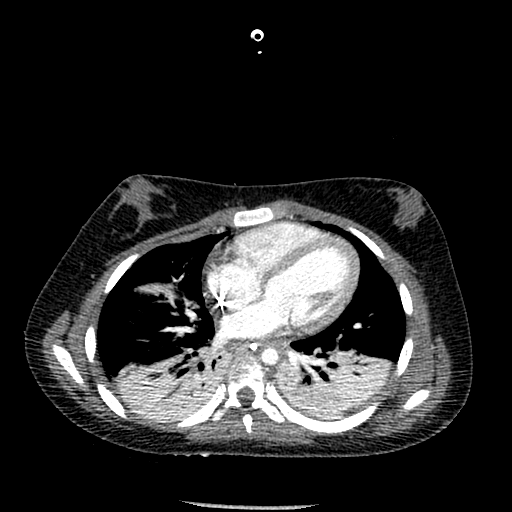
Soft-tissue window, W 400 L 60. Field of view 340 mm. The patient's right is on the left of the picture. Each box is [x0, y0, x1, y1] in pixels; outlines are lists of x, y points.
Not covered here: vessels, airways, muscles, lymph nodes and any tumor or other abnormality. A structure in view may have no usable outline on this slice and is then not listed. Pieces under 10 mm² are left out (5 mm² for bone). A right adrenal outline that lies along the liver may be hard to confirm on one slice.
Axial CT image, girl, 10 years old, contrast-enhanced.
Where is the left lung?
Outline 357,241 373,254 393,282 399,296 405,333 395,360 369,355 354,347 343,349 340,346 341,333 335,338 331,349 324,350 318,345 310,353 305,353 293,347 293,343 315,336 329,327 352,301 362,267 360,254 354,244 with a hole 356,321 362,323 359,330 351,327.
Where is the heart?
Outline 275,221 308,224 332,232 350,243 360,264 355,290 343,311 328,326 311,335 294,339 232,337 216,326 206,307 201,283 204,264 213,247 223,238 251,226.
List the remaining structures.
- Right breast: outline 134,174 225,185 229,194 224,204 206,217 145,239 92,269 77,267 72,262 71,249 79,231 106,196
- Right lung: outline 210,235 219,235 220,238 205,257 200,281 203,305 213,322 211,337 203,344 182,346 179,352 148,363 132,359 114,375 109,373 98,349 98,326 102,307 112,289 151,250 with a hole 182,273 184,277 180,288 200,305 197,313 201,319 196,323 198,327 193,334 173,341 169,333 159,330 166,325 184,323 184,316 172,316 167,306 155,303 153,298 139,296 133,288 146,281 165,281
- Spinal canal: outline 244,387 251,389 254,393 254,397 250,403 244,404 238,400 237,393 241,388
- Esophagus: [242, 340, 261, 353]
- Left breast: outline 344,177 384,178 416,189 426,200 443,234 449,254 446,270 436,275 422,273 373,230 348,217 305,204 293,195 298,184
- Skeleton: outline 55,345 64,349 69,354 77,372 82,379 81,383 77,382 58,360 54,353 53,347; outline 89,328 93,329 95,337 95,350 91,361 88,358 85,350 85,336; outline 99,385 103,385 119,402 122,407 124,416 117,414 103,400 98,390; outline 133,255 136,257 135,259 113,286 108,291 106,291 106,284 114,270 124,260; outline 249,365 260,367 264,387 269,382 292,409 318,426 339,426 369,406 373,406 373,410 366,419 350,429 341,432 318,432 293,422 285,416 283,421 278,422 269,417 260,407 253,407 252,402 255,393 249,386 245,385 236,392 238,406 226,407 225,403 229,397 226,390 221,401 207,419 189,426 179,425 182,421 180,419 187,416 187,411 195,412 208,405 216,396 219,385 223,384 227,388 232,382 238,383 244,378 245,376 242,374 249,373 249,368 246,367; [213, 411, 221, 420]; outline 259,208 269,208 273,215 271,219 251,225 236,225 234,223 234,216 236,213 255,210; [243, 414, 252, 432]; outline 351,228 361,232 369,238 380,249 383,256 382,257 377,255 359,237 351,231; outline 409,341 411,342 411,353 405,367 400,372 400,368 398,365 400,355 405,344; outline 402,284 407,289 412,301 412,310 410,313 408,313 404,309 402,304 400,296 400,286; outline 420,390 426,390 428,392 426,398 412,408 406,408 404,405 410,397
- Outer skin contour: outline 134,173 240,186 363,176 396,180 414,188 427,201 441,226 467,315 472,376 469,392 459,410 440,431 416,445 393,453 360,457 275,459 237,455 151,455 103,441 73,423 49,400 30,370 24,347 26,324 41,289 84,223 112,190